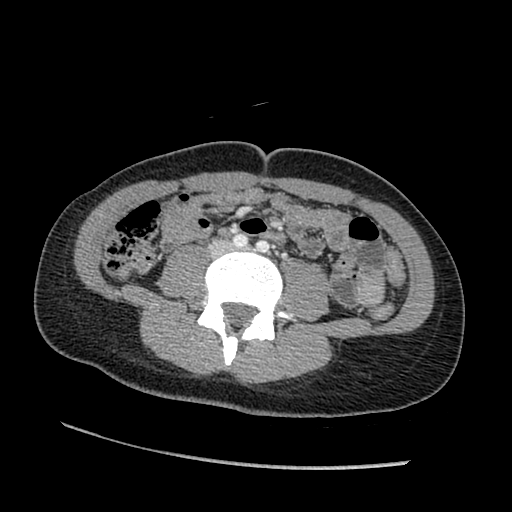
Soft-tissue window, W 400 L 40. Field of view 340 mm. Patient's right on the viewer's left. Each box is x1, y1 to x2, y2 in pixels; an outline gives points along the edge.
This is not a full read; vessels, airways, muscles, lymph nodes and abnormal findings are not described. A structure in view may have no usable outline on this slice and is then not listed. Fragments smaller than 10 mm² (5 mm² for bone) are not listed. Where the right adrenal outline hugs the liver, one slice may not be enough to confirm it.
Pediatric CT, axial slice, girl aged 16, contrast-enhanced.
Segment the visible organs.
- Large intestine: outline [153, 199, 158, 199, 162, 203, 162, 218, 158, 223, 157, 234, 149, 241, 157, 256, 157, 263, 144, 276, 132, 271, 124, 281, 114, 281, 101, 264, 106, 236, 111, 227, 124, 214]; outline [250, 188, 262, 188, 267, 194, 283, 192, 286, 195, 271, 197, 254, 203, 234, 205, 212, 205, 203, 203, 198, 198, 199, 194, 202, 193, 223, 192]; outline [388, 301, 393, 302, 395, 311, 387, 319, 375, 319, 367, 314, 367, 310, 383, 302]; outline [388, 246, 393, 246, 398, 250, 405, 266, 405, 278, 403, 283, 398, 287, 394, 287, 388, 281, 386, 274, 386, 249]; 24.6 cm²
- Small intestine: outline [179, 192, 188, 192, 193, 195, 202, 204, 201, 206, 206, 209, 213, 207, 235, 207, 226, 212, 208, 215, 212, 220, 213, 228, 211, 233, 204, 239, 183, 243, 163, 253, 159, 248, 159, 242, 161, 238, 160, 223, 164, 216, 164, 202, 170, 200]; outline [284, 196, 290, 196, 295, 202, 310, 208, 338, 210, 353, 216, 364, 214, 375, 221, 384, 246, 382, 301, 365, 307, 360, 303, 347, 307, 333, 298, 329, 278, 340, 251, 325, 246, 317, 257, 310, 258, 291, 241, 280, 246, 263, 237, 246, 235, 240, 229, 242, 218, 258, 215, 276, 232, 286, 233, 281, 213, 270, 203, 271, 199]; 45.3 cm²
- Bones: outline [232, 252, 249, 252, 268, 259, 281, 278, 281, 292, 272, 312, 274, 337, 271, 340, 249, 340, 242, 337, 260, 311, 256, 306, 235, 301, 220, 304, 225, 334, 237, 339, 235, 356, 227, 365, 221, 336, 212, 328, 200, 325, 198, 319, 206, 305, 204, 302, 207, 302, 207, 269, 215, 260]; x1=278 y1=312 x2=288 y2=317
- Skin surface: outline [224, 140, 246, 142, 266, 150, 305, 148, 341, 156, 384, 178, 424, 216, 453, 259, 461, 283, 465, 312, 459, 357, 440, 389, 418, 403, 383, 413, 337, 418, 261, 417, 137, 391, 89, 365, 62, 355, 47, 343, 36, 323, 34, 287, 44, 243, 63, 210, 80, 195, 137, 162, 197, 144]